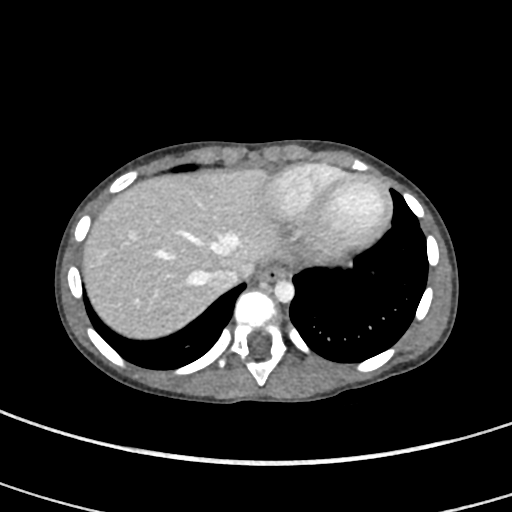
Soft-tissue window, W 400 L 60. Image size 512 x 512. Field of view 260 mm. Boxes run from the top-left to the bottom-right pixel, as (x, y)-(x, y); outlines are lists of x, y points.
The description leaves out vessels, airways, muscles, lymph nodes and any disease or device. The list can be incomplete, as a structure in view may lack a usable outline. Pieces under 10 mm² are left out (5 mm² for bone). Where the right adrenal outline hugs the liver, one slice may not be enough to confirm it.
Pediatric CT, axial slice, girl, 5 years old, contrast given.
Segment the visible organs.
Liver: outline (250, 169) (264, 170) (268, 174) (262, 204) (280, 241) (296, 261) (293, 264) (283, 261) (267, 263) (244, 279) (230, 268) (211, 271) (207, 275) (207, 286) (214, 294) (213, 299) (190, 320) (164, 335) (132, 337) (112, 327) (99, 314) (90, 297) (83, 267) (88, 234) (103, 210) (123, 191) (153, 178)
Right lung: outline (239, 286) (242, 288) (233, 302) (231, 314) (213, 344) (196, 359) (168, 369) (144, 367) (123, 357) (96, 330) (89, 314) (91, 309) (97, 319) (116, 336) (132, 342) (153, 342) (177, 334) (199, 318) (220, 297)
Spinal canal: (251, 336)-(268, 353)
Esophagus: (259, 265)-(286, 282)
Heart: outline (301, 162) (320, 162) (367, 174) (387, 189) (391, 198) (388, 225) (357, 255) (337, 261) (305, 259) (293, 252) (280, 237) (264, 204) (264, 194) (270, 181) (283, 167)
Left lung: outline (394, 192) (403, 199) (417, 220) (425, 239) (427, 274) (415, 312) (405, 330) (382, 351) (360, 361) (329, 359) (304, 340) (290, 318) (290, 305) (296, 296) (293, 279) (306, 271) (354, 271) (356, 261) (392, 228) with a hole (366, 267) (376, 270) (374, 278) (363, 271)
Skeleton: (67, 267)-(81, 297); (75, 216)-(90, 241); outline (88, 329) (93, 330) (119, 356) (122, 361) (122, 365) (116, 364) (108, 359) (95, 346) (88, 335); (110, 172)-(136, 192); outline (225, 329) (229, 332) (229, 341) (224, 350) (213, 361) (206, 366) (190, 373) (180, 374) (176, 372) (180, 368) (194, 362) (207, 353) (217, 342); outline (249, 292) (260, 292) (267, 296) (273, 303) (275, 313) (262, 325) (253, 327) (247, 334) (246, 343) (248, 352) (242, 357) (231, 348) (234, 344) (234, 333) (238, 325) (235, 314) (237, 303) (243, 294); outline (269, 325) (275, 326) (277, 328) (280, 333) (281, 340) (285, 349) (279, 360) (267, 375) (263, 384) (260, 385) (248, 369) (247, 365) (251, 362) (266, 362) (272, 357) (272, 335) (266, 328); (290, 329)-(307, 351); (352, 160)-(366, 170); outline (391, 349) (393, 350) (393, 353) (379, 367) (369, 371) (361, 371) (358, 368) (358, 366) (364, 361); (404, 194)-(423, 216); (416, 288)-(432, 319); (427, 236)-(438, 265)
Outer skin contour: outline (275, 140) (324, 140) (358, 148) (395, 169) (428, 199) (447, 230) (457, 266) (456, 314) (442, 346) (413, 369) (327, 399) (303, 403) (213, 405) (178, 401) (136, 390) (95, 366) (68, 335) (58, 311) (54, 284) (62, 236) (82, 200) (111, 173) (160, 148) (201, 141)